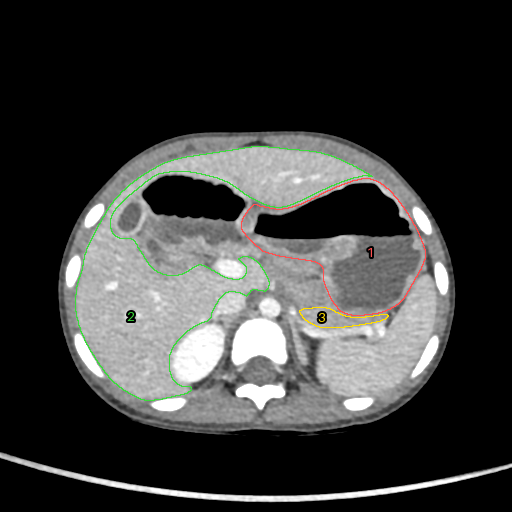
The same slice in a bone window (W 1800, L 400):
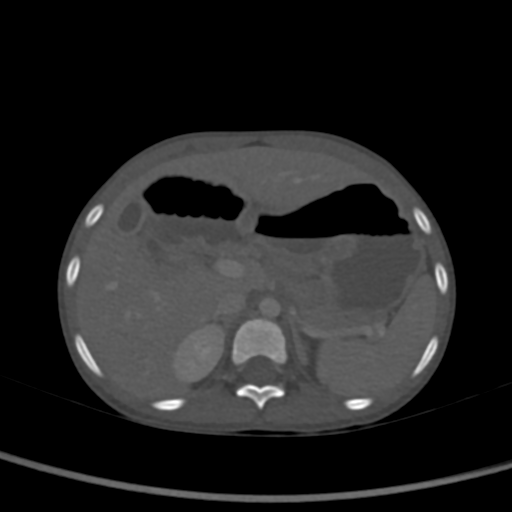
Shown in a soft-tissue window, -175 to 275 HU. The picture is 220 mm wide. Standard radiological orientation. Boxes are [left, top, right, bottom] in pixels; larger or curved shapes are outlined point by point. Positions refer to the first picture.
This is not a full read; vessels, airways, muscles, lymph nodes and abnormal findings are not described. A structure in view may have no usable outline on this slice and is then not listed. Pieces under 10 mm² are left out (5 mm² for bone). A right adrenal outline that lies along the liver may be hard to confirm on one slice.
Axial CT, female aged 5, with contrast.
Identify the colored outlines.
1: stomach
2: liver
3: pancreas
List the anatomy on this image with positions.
- Spinal canal: outline 254,355 266,356 273,362 275,366 275,377 269,383 258,385 250,383 244,379 242,375 244,363 247,359
- Liver: outline 251,146 321,152 372,176 342,181 282,207 263,204 216,177 189,171 159,173 130,194 113,212 111,230 120,238 133,239 148,263 158,272 177,275 201,264 225,277 238,279 246,272 238,258 248,256 260,264 269,281 265,291 253,289 246,296 239,292 226,292 218,300 211,317 188,330 173,346 169,355 171,376 178,384 190,386 190,391 162,399 140,399 108,377 80,331 75,294 86,248 113,200 144,173 173,159
- Gallbladder: outline 131,198 137,198 143,203 146,210 146,217 142,226 136,234 131,236 121,236 114,229 114,216 119,208
- Spleen: outline 423,274 430,276 434,283 435,318 427,341 408,373 389,389 372,395 344,396 329,389 318,378 316,370 320,343 329,339 380,340
- Stomach: outline 361,178 380,182 398,199 419,233 425,259 398,304 378,313 351,315 340,311 331,300 323,281 323,269 318,263 262,251 242,231 241,221 253,204 287,208
- Pancreas: outline 312,307 330,308 336,312 351,317 364,317 379,314 387,314 388,316 380,321 359,325 344,327 319,327 305,320 299,312 299,310 303,308
- Duodenum: outline 170,173 213,178 248,198 250,203 240,216 238,227 251,244 252,251 248,254 205,253 203,261 174,273 156,268 138,243 149,215 139,192 152,179
- Large intestine: outline 267,254 290,260 306,261 319,266 321,283 331,304 303,307 296,306 264,263 263,258
- Right adrenal gland: [213, 316, 232, 328]
- Left adrenal gland: [288, 315, 308, 365]
- Right kidney: outline 208,323 218,324 223,329 224,346 221,356 215,366 204,377 190,384 181,383 175,378 172,371 173,352 188,333
- Skeleton: [65, 255, 81, 287]; [74, 333, 103, 377]; [84, 203, 104, 227]; [151, 397, 185, 411]; outline 253,318 267,318 279,326 285,338 285,352 287,356 283,363 277,364 268,357 259,354 250,357 240,364 235,364 233,362 232,345 235,334 244,322; outline 248,383 252,383 260,387 267,384 280,384 284,390 284,394 279,398 271,397 265,402 263,407 260,409 252,399 245,396 239,397 236,395 236,390 240,386; [344, 397, 373, 410]; [411, 336, 438, 377]; [412, 207, 431, 234]; [434, 262, 448, 294]
- Outer skin contour: outline 272,130 320,132 358,144 387,162 424,203 442,234 454,277 453,318 441,358 424,385 399,408 371,423 332,433 197,433 132,420 110,406 90,387 76,367 66,343 59,312 58,282 70,233 96,192 124,164 147,148 185,134